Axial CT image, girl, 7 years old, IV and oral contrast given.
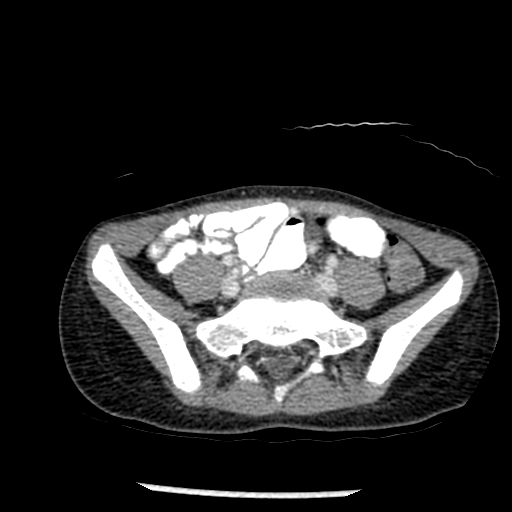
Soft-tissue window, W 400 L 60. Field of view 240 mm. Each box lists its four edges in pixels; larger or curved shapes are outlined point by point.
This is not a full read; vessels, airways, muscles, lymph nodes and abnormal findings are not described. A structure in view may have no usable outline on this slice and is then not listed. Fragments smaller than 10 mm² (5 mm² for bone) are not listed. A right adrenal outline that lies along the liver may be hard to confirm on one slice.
On this slice:
- Small intestine: outline (279, 201) (287, 204) (304, 221) (301, 236) (307, 259) (297, 268) (268, 270) (245, 277) (233, 253) (195, 253) (180, 259) (164, 274) (157, 270) (146, 254) (146, 246) (158, 233) (186, 215) (242, 210); left=326, top=216, right=383, bottom=258
- Large intestine: left=304, top=213, right=330, bottom=241; left=382, top=232, right=425, bottom=293
- Skeleton: outline (105, 244) (109, 245) (113, 251) (124, 275) (138, 294) (154, 310) (179, 328) (185, 347) (199, 375) (200, 384) (193, 391) (187, 392) (176, 386) (160, 346) (147, 324) (94, 275) (92, 261) (100, 247); outline (257, 297) (270, 297) (283, 302) (300, 299) (322, 302) (340, 319) (361, 326) (366, 338) (342, 352) (321, 357) (319, 344) (307, 337) (286, 345) (252, 339) (241, 345) (238, 354) (222, 356) (211, 351) (196, 335) (196, 328) (202, 322) (223, 316) (244, 299); left=238, top=366, right=257, bottom=381; left=276, top=386, right=286, bottom=401; left=307, top=361, right=322, bottom=374; outline (456, 271) (462, 279) (458, 301) (434, 316) (416, 333) (401, 354) (391, 374) (382, 383) (377, 384) (369, 381) (367, 374) (384, 333) (391, 326) (405, 319) (426, 303)
- Outer skin contour: outline (246, 185) (303, 185) (334, 189) (400, 214) (444, 226) (468, 238) (483, 255) (493, 276) (499, 304) (499, 326) (487, 363) (465, 400) (432, 419) (391, 429) (337, 433) (270, 429) (234, 435) (167, 431) (116, 417) (89, 402) (67, 370) (58, 329) (64, 281) (85, 237) (95, 226) (115, 216)